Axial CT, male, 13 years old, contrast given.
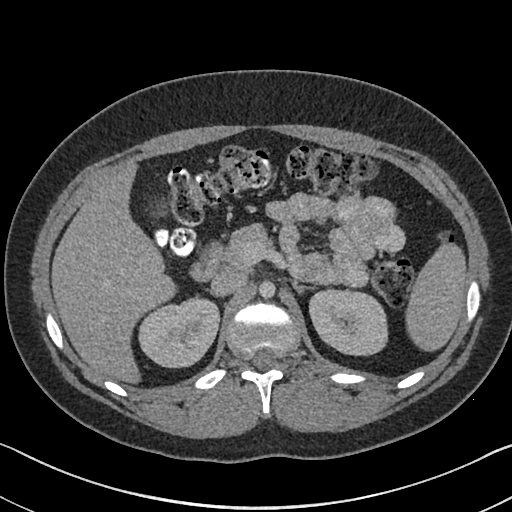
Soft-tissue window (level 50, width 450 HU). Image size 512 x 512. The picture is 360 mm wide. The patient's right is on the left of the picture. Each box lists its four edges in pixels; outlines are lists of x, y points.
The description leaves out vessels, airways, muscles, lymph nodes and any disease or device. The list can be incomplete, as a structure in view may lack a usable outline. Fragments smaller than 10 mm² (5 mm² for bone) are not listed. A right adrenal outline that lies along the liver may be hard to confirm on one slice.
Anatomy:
| Structure | Location |
|---|---|
| Spinal canal | left=253, top=348, right=274, bottom=371 |
| Liver | outline (134, 163) (137, 167) (127, 198) (129, 216) (162, 255) (165, 271) (177, 287) (174, 297) (143, 313) (133, 327) (130, 350) (142, 378) (139, 384) (108, 377) (82, 360) (66, 334) (52, 286) (54, 254) (69, 224) (103, 182) |
| Spleen | outline (448, 243) (456, 244) (462, 250) (466, 261) (461, 312) (449, 340) (438, 349) (424, 351) (418, 348) (406, 333) (405, 311) (418, 272) (441, 246) |
| Pancreas | outline (251, 223) (260, 223) (273, 240) (273, 244) (268, 248) (262, 248) (258, 245) (246, 245) (242, 249) (242, 258) (246, 266) (245, 271) (219, 271) (219, 268) (222, 264) (224, 251) (231, 234) (236, 229) |
| Duodenum | left=189, top=238, right=224, bottom=282 |
| Small intestine | outline (294, 193) (338, 201) (353, 195) (376, 195) (389, 199) (398, 207) (395, 221) (405, 233) (405, 243) (395, 253) (378, 249) (364, 262) (369, 275) (364, 287) (300, 281) (290, 274) (279, 245) (282, 227) (264, 210) (267, 202) (286, 200) with a hole (314, 217) (321, 221) (332, 218) (340, 225) (328, 233) (332, 261) (316, 251) (302, 256) (296, 253) (295, 245) (301, 234) (295, 225) |
| Large intestine | outline (228, 145) (268, 149) (273, 155) (277, 174) (275, 181) (265, 189) (248, 188) (228, 193) (221, 204) (207, 204) (204, 207) (205, 218) (196, 227) (202, 240) (199, 253) (188, 259) (165, 255) (152, 235) (146, 210) (152, 184) (162, 172) (177, 164) (194, 172) (215, 172) (218, 154); outline (299, 144) (318, 146) (334, 152) (349, 151) (368, 154) (377, 161) (377, 173) (373, 178) (363, 182) (356, 193) (340, 199) (318, 195) (312, 181) (295, 179) (286, 170) (288, 154); left=370, top=257, right=417, bottom=310; left=437, top=228, right=455, bottom=243 |
| Right adrenal gland | left=204, top=288, right=214, bottom=295 |
| Left adrenal gland | outline (290, 278) (296, 285) (308, 285) (319, 288) (307, 289) (304, 291) (303, 296) (299, 296) (297, 295) (297, 292) (291, 285) |
| Right kidney | outline (193, 297) (206, 298) (218, 307) (220, 318) (215, 336) (206, 352) (193, 364) (179, 368) (161, 366) (149, 358) (140, 347) (138, 340) (140, 323) (147, 315) (164, 306) (179, 305) |
| Left kidney | outline (325, 289) (362, 292) (379, 301) (387, 320) (387, 342) (379, 352) (361, 356) (347, 355) (330, 347) (319, 337) (310, 316) (309, 304) (316, 292) |
| Bones | outline (49, 315) (56, 323) (60, 331) (60, 347) (52, 339) (48, 330) (47, 319); left=105, top=381, right=125, bottom=395; left=195, top=370, right=224, bottom=388; left=235, top=304, right=289, bottom=324; outline (273, 369) (279, 370) (282, 373) (282, 376) (279, 379) (274, 379) (271, 382) (269, 393) (269, 410) (267, 412) (264, 412) (262, 397) (257, 385) (253, 381) (243, 378) (241, 374) (242, 372) (248, 370) (251, 372) (264, 374); left=332, top=373, right=363, bottom=383; outline (418, 372) (422, 372) (423, 374) (420, 379) (415, 383) (407, 387) (398, 386) (398, 384) (402, 380); left=467, top=282, right=478, bottom=318 |
| Skin surface | outline (228, 70) (320, 72) (361, 80) (396, 92) (446, 124) (475, 155) (493, 181) (511, 220) (510, 338) (479, 386) (437, 423) (393, 443) (331, 459) (264, 457) (237, 463) (174, 459) (124, 445) (83, 425) (61, 409) (26, 368) (12, 338) (2, 298) (2, 258) (16, 208) (37, 171) (71, 132) (117, 100) (168, 80) |